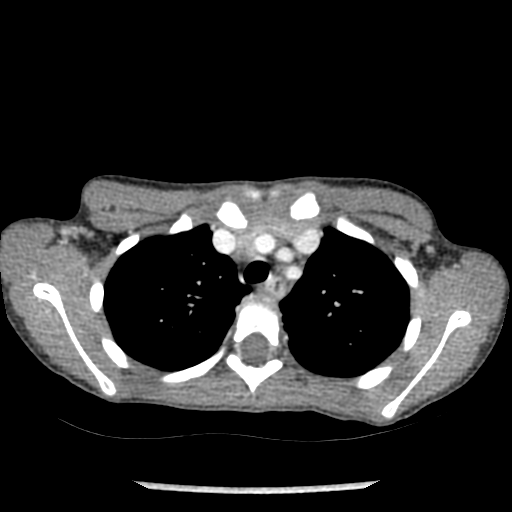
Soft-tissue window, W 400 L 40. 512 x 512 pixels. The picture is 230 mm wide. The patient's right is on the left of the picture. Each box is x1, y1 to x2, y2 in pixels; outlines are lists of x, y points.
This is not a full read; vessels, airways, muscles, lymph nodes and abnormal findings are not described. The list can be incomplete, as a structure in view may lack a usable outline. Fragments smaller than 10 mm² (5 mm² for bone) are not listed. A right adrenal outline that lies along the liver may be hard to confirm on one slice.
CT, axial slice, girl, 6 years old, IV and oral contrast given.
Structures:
- Right lung: outline [204, 225, 211, 233, 214, 250, 233, 263, 238, 282, 249, 289, 233, 307, 233, 319, 217, 348, 208, 357, 180, 369, 161, 369, 133, 357, 118, 343, 104, 307, 104, 287, 119, 259, 141, 242, 156, 236, 166, 238, 189, 232]
- Spinal canal: outline [252, 333, 262, 334, 267, 340, 268, 344, 267, 357, 262, 362, 256, 364, 250, 364, 245, 362, 240, 354, 240, 345, 242, 341, 244, 338]
- Esophagus: outline [274, 275, 279, 275, 284, 280, 286, 285, 286, 293, 280, 300, 274, 303, 263, 302, 258, 298, 256, 288, 260, 283]
- Left lung: outline [328, 228, 365, 242, 380, 252, 407, 287, 407, 323, 397, 346, 357, 375, 326, 375, 305, 367, 290, 348, 290, 335, 284, 326, 280, 307, 304, 274, 309, 258, 320, 247]
- Skeleton: outline [38, 283, 47, 283, 57, 290, 67, 320, 76, 339, 92, 363, 113, 384, 115, 389, 114, 393, 110, 395, 102, 389, 97, 378, 88, 367, 72, 341, 63, 319, 55, 306, 50, 301, 39, 298, 34, 294, 33, 288]; x1=89 y1=283 x2=103 y2=311; x1=103 y1=339 x2=126 y2=367; x1=116 y1=235 x2=138 y2=253; outline [220, 352, 222, 353, 221, 356, 203, 374, 191, 377, 187, 380, 177, 382, 172, 382, 166, 379, 166, 377, 170, 374, 196, 366, 212, 358]; x1=170 y1=214 x2=191 y2=232; x1=219 y1=203 x2=245 y2=227; outline [231, 354, 237, 356, 241, 363, 245, 366, 251, 366, 254, 368, 261, 368, 272, 360, 278, 360, 282, 364, 279, 369, 261, 381, 252, 391, 244, 379, 228, 365, 227, 358]; outline [248, 305, 261, 306, 274, 314, 275, 321, 278, 327, 278, 341, 276, 345, 272, 345, 260, 331, 253, 331, 239, 341, 236, 341, 234, 339, 234, 335, 237, 330, 239, 313, 243, 308]; outline [306, 194, 312, 194, 314, 196, 318, 206, 318, 212, 310, 218, 296, 219, 291, 213, 291, 206, 298, 199]; x1=337 y1=219 x2=372 y2=242; x1=359 y1=367 x2=389 y2=388; outline [457, 310, 466, 311, 470, 315, 470, 321, 464, 326, 456, 327, 449, 333, 435, 361, 404, 396, 393, 414, 390, 417, 383, 415, 383, 409, 406, 389, 430, 359, 442, 339, 450, 316]; x1=395 y1=258 x2=417 y2=286; x1=405 y1=317 x2=420 y2=349
- Outer skin contour: outline [105, 175, 178, 182, 296, 176, 351, 176, 392, 182, 417, 195, 451, 239, 486, 252, 503, 267, 510, 276, 510, 302, 495, 342, 477, 371, 447, 396, 395, 423, 369, 425, 301, 411, 198, 411, 109, 401, 61, 377, 29, 350, 1, 303, 0, 272, 1, 228, 25, 218, 69, 214, 85, 187]